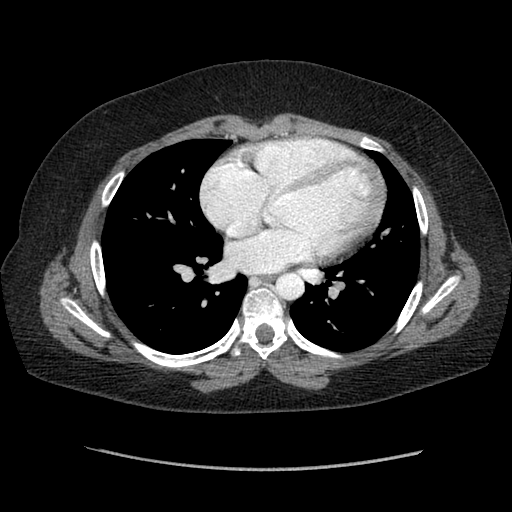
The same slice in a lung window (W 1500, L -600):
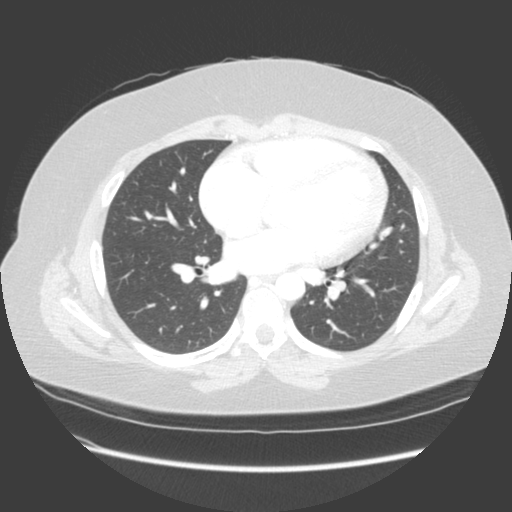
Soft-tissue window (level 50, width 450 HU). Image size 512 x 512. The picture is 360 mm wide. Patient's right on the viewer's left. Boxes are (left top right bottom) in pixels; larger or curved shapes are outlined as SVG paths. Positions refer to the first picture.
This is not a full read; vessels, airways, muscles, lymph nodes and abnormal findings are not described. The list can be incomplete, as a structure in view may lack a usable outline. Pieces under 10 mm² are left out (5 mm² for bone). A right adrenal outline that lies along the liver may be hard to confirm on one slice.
Axial CT, boy aged 13, IV and oral contrast given.
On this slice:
| Organ or tissue | Where |
|---|---|
| Right lung | outline M187 140L229 142L204 172L197 191L201 213L221 237V256L210 264L206 255H197L194 259L198 270L186 263H173L171 268L185 284L198 277L202 282L217 286L240 275L247 282L229 328L216 341L194 351L169 353L145 343L118 314L106 283L102 233L108 209L126 177L151 154Z with a hole M173 181L176 183L174 192L169 188Z with a hole M167 208L178 223L176 226L167 220H149L145 216L148 211L165 217Z with a hole M204 296L208 304L202 309L199 302Z |
| Heart | outline M292 136L326 138L358 150L376 165L385 184L383 209L370 236L350 254L327 265L280 268L255 261L234 247L211 224L200 205L202 180L227 151L248 142Z |
| Vertebral canal | (256 325 272 341) |
| Esophagus | (260 274 275 282) |
| Left lung | outline M373 152L383 156L397 171L411 195L419 231V262L415 282L387 330L364 347L338 351L305 337L294 323L290 309L304 295L307 285L319 286L328 281L323 299L328 306L346 288V282L342 269L339 268L333 278L328 277L325 270L339 266L367 246L372 250L378 245L377 241L392 230L390 226L380 228L388 201V185L371 155Z with a hole M357 277L366 280L374 292L373 296L353 280Z with a hole M327 319L340 331L334 330L325 321Z |
| Bone | outline M62 299H68L74 302L97 326L107 332L109 335L105 336L100 334L75 316L65 306L62 302Z; (90 242 104 293); outline M121 172L123 173V176L111 199L105 205L102 202V194L104 189L110 180Z; outline M238 325L239 332L225 351L217 354L211 359L187 366L173 367L161 365L147 358L135 346L136 343L141 344L158 352L169 355L190 354L205 348H213L210 351L214 352L218 348V346L227 342L232 337Z; outline M258 289H273L281 307L282 321L286 325L291 320L296 330L305 339L334 353L338 357L312 353L300 347L286 328L283 331L286 339L271 351L265 359L248 342L241 341L246 317L244 314L245 299L252 290Z with a hole M264 322L273 328L274 336L271 346L261 348L256 344L255 329Z; (360 137 381 150); outline M419 283H421V294L415 309L402 328L396 331L400 314L413 289Z; outline M414 188H416L420 193L426 209L428 221L425 233L420 228L416 212V205L414 201L413 192Z; outline M452 277L457 278L456 284L453 288L428 311L424 312L422 310L423 307L436 294L448 279Z |
| Body surface (skin) | outline M245 60L312 62L391 86L428 104L471 150L495 189L510 227L511 240L510 294L493 349L481 367L428 387L365 405L271 413H190L151 409L56 385L29 371L14 338L2 298L0 266L16 240L24 197L46 155L77 121L110 100L200 68Z |